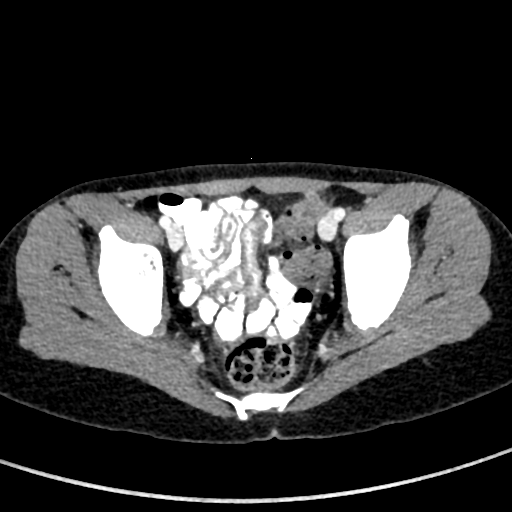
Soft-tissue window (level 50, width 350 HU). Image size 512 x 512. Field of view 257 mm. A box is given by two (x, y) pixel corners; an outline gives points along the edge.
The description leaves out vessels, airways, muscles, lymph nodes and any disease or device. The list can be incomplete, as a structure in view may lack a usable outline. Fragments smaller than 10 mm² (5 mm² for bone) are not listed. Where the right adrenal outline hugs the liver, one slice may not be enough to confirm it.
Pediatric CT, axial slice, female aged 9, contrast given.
Structures:
| Organ or tissue | Where |
|---|---|
| Small intestine | outline (169, 191) (216, 198) (247, 196) (271, 213) (271, 248) (278, 257) (280, 274) (297, 288) (309, 288) (315, 298) (312, 310) (293, 339) (256, 333) (227, 344) (218, 337) (211, 324) (206, 325) (202, 321) (194, 306) (182, 304) (179, 299) (181, 278) (176, 265) (185, 244) (184, 227) (160, 211) (157, 202) (159, 194); about 37.3 cm² on this slice |
| Large intestine | outline (323, 191) (332, 192) (335, 199) (318, 219) (313, 237) (329, 247) (333, 274) (327, 293) (320, 297) (310, 287) (297, 286) (282, 275) (279, 256) (273, 249) (272, 225) (285, 206); about 11.3 cm² on this slice |
| Rectum | outline (256, 335) (272, 335) (286, 341) (293, 350) (295, 367) (290, 378) (275, 389) (244, 391) (234, 387) (228, 381) (224, 372) (224, 361) (227, 353) (237, 342) (245, 337); about 8.4 cm² on this slice |
| Skeleton | outline (106, 225) (111, 226) (121, 239) (153, 246) (161, 256) (161, 317) (148, 335) (130, 329) (102, 292) (98, 273) (101, 252) (99, 233); outline (300, 388) (301, 390) (287, 402) (282, 410) (279, 410) (278, 406) (272, 406) (263, 410) (247, 408) (244, 410) (247, 416) (244, 419) (239, 417) (236, 408) (231, 402) (216, 395) (216, 392) (219, 392) (241, 401) (246, 396) (253, 393) (283, 394) (292, 392); outline (397, 214) (408, 221) (408, 279) (389, 315) (377, 327) (370, 326) (364, 330) (352, 321) (348, 308) (344, 248) (353, 235) (385, 229) |
| Outer skin contour | outline (247, 162) (322, 162) (420, 174) (465, 192) (509, 225) (510, 387) (429, 417) (356, 435) (264, 441) (239, 447) (179, 445) (132, 433) (98, 429) (1, 398) (0, 241) (3, 234) (45, 201) (83, 182) (196, 164) |